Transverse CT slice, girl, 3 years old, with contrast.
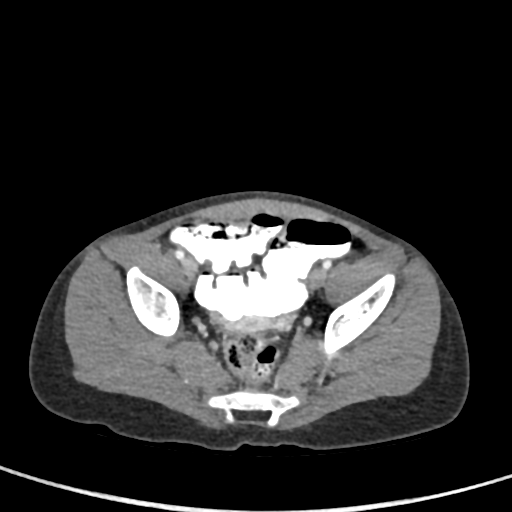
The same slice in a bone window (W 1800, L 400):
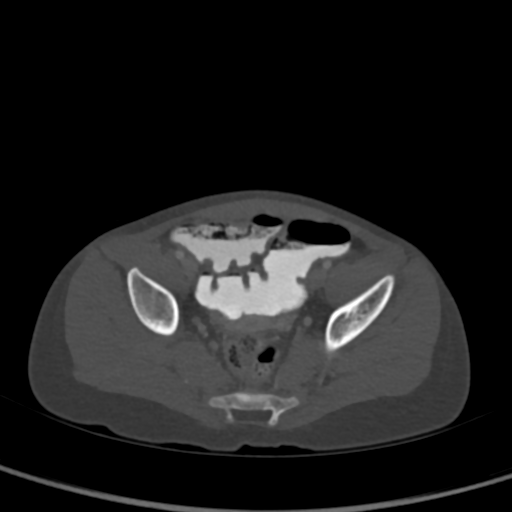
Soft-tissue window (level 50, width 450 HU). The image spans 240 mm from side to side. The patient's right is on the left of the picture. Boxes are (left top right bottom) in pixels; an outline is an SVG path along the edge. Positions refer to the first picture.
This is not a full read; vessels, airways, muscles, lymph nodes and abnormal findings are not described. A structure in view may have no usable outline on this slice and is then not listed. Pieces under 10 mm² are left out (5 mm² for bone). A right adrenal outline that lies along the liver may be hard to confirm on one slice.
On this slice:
[{"structure": "large bowel", "location": ["outline M256 212L339 223L351 231V246L343 257H325L315 262L305 280L309 295L301 307L276 316L246 314L226 320L204 308L194 298L199 263L170 238V233L175 226L187 220H242Z"]},
{"structure": "rectum", "location": ["(222 333 277 385)"]},
{"structure": "uterus with cervix", "location": ["(225 316 274 332)"]},
{"structure": "bone", "location": ["(127 266 179 336)", "outline M236 392L272 394L281 398H289L294 396L298 400V403L281 413L276 423L273 425L268 423L272 415V411L270 409L260 408L238 409L231 407L229 411L232 420L230 421L227 418V412L224 408L212 406L209 404V401L212 397L225 396Z", "outline M386 274L393 275L394 284L384 308L361 333L329 357L325 352L323 344L326 326L332 312L365 291Z"]},
{"structure": "body surface (skin)", "location": ["outline M244 190L285 192L321 202L394 234L429 261L455 303L469 356L467 394L459 412L448 423L414 437L341 451H313L293 446H251L212 451L174 442L150 443L131 439L96 425L61 417L40 402L30 381V347L44 301L64 267L83 248L111 230L191 200Z"]}]